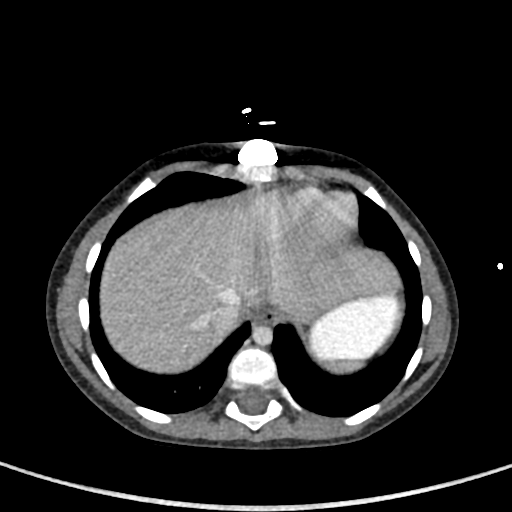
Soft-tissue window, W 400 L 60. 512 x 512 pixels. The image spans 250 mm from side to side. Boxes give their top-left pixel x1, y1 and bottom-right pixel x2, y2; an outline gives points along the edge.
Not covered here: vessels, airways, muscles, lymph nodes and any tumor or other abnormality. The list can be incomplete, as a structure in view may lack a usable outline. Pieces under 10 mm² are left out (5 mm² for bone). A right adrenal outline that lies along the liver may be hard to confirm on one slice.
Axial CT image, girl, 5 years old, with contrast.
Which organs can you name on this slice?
Vertebral canal, right lung, left lung, heart, esophagus, liver, spleen and stomach.
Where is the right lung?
Outline [179, 172, 206, 174, 233, 181, 240, 187, 224, 195, 190, 199, 153, 211, 113, 240, 103, 258, 97, 282, 97, 317, 105, 342, 130, 368, 167, 378, 184, 376, 199, 368, 245, 324, 249, 332, 231, 354, 223, 380, 209, 399, 183, 411, 159, 411, 128, 396, 104, 366, 90, 330, 90, 287, 102, 247, 118, 219, 135, 200].
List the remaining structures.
- Vertebral canal: outline [249, 385, 253, 385, 260, 389, 264, 393, 266, 398, 265, 408, 262, 411, 255, 414, 249, 414, 244, 411, 239, 406, 238, 403, 240, 394]
- Left lung: outline [361, 196, 388, 215, 405, 241, 419, 275, 421, 327, 403, 374, 384, 396, 349, 415, 325, 415, 299, 403, 281, 380, 272, 350, 274, 330, 281, 324, 290, 326, 308, 359, 323, 373, 336, 378, 353, 376, 365, 370, 395, 343, 406, 317, 406, 287, 395, 262, 383, 249, 368, 243, 361, 233]
- Heart: outline [290, 183, 316, 184, 331, 190, 350, 190, 354, 194, 358, 210, 357, 229, 349, 244, 334, 257, 313, 261, 285, 259, 269, 251, 252, 230, 247, 217, 250, 199, 261, 190]
- Esophagus: x1=255 y1=306 x2=278 y2=326
- Liver: outline [252, 189, 245, 205, 245, 218, 252, 234, 271, 255, 290, 262, 317, 263, 333, 260, 351, 246, 376, 249, 393, 265, 401, 288, 391, 287, 343, 299, 306, 325, 293, 314, 261, 302, 201, 360, 172, 373, 147, 370, 121, 356, 106, 335, 100, 307, 104, 266, 115, 242, 139, 223, 161, 212]
- Spleen: outline [336, 360, 360, 360, 364, 361, 365, 364, 354, 371, 339, 374, 327, 370, 320, 364, 321, 362, 325, 361]
- Stomach: outline [393, 289, 399, 293, 399, 319, 386, 342, 370, 357, 322, 361, 313, 357, 306, 342, 306, 335, 318, 317, 341, 302]
- Bone: x1=78 y1=299 x2=89 y2=327; x1=86 y1=244 x2=99 y2=270; x1=92 y1=356 x2=109 y2=384; x1=130 y1=179 x2=153 y2=199; x1=138 y1=407 x2=168 y2=423; outline [271, 401, 275, 401, 279, 404, 279, 413, 256, 429, 253, 429, 231, 417, 226, 411, 228, 405, 230, 403, 234, 403, 241, 413, 249, 416, 257, 416, 266, 412, 268, 405]; outline [242, 352, 265, 353, 268, 355, 274, 366, 274, 373, 272, 377, 263, 383, 236, 384, 231, 375, 231, 366, 236, 357]; outline [242, 164, 258, 166, 273, 165, 277, 170, 277, 175, 274, 179, 269, 179, 266, 181, 247, 180, 243, 178, 239, 170, 239, 167]; x1=347 y1=406 x2=378 y2=425; x1=366 y1=188 x2=383 y2=205; x1=406 y1=350 x2=421 y2=375; x1=409 y1=243 x2=419 y2=262; x1=422 y1=298 x2=431 y2=322
- Body surface (skin): outline [249, 139, 336, 152, 372, 170, 423, 225, 451, 276, 457, 299, 458, 326, 446, 368, 413, 407, 360, 441, 240, 450, 144, 438, 109, 417, 77, 387, 52, 345, 46, 320, 50, 273, 62, 247, 87, 213, 128, 174, 160, 154, 192, 144]